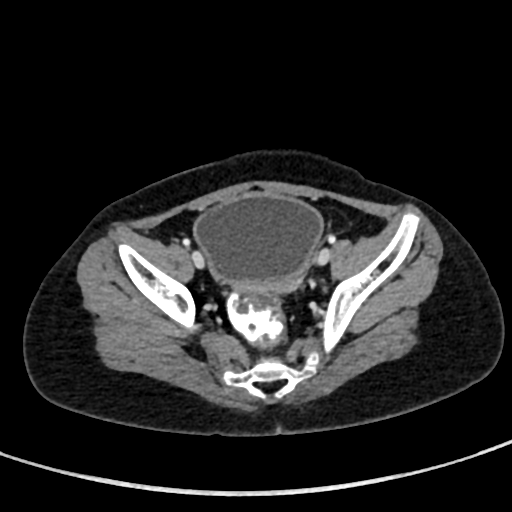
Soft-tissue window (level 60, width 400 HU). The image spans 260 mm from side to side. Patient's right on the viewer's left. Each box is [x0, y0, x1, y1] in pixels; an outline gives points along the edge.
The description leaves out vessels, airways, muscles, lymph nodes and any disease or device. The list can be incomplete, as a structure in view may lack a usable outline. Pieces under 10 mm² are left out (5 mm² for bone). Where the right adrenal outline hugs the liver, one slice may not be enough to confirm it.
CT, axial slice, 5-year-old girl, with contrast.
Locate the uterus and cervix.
Outline 304,273 306,274 298,286 294,290 287,293 253,290 236,291 231,287 232,285 253,285 287,281.
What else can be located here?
- Urinary bladder: outline 254,191 295,198 311,206 321,216 321,234 305,265 292,278 259,283 226,281 216,273 194,235 193,225 201,214 222,202
- Large intestine: outline 232,291 238,293 277,294 286,323 287,332 285,338 276,346 268,349 256,349 252,346 229,319 226,303
- Skeleton: outline 123,244 128,245 153,266 188,290 195,309 191,327 187,327 170,317 136,286 129,276 119,253 119,247; outline 311,354 317,355 317,362 314,365 314,375 307,380 299,381 293,389 284,393 280,397 276,394 288,383 288,379 285,377 269,381 253,381 251,385 259,390 264,397 254,395 244,387 228,384 224,379 224,374 228,371 234,374 241,374 250,371 258,364 267,361 280,363 292,370 300,370 307,365 307,361; outline 406,214 412,214 418,218 408,252 400,264 359,305 338,340 327,351 324,345 324,323 335,289 344,280 365,269 387,247
- Outer skin contour: outline 277,146 304,147 333,157 374,180 424,201 461,233 483,263 503,313 504,342 492,370 464,391 405,415 348,429 265,439 182,435 127,427 68,411 44,398 31,382 24,363 22,335 26,314 47,272 91,219 112,202 172,174 231,154